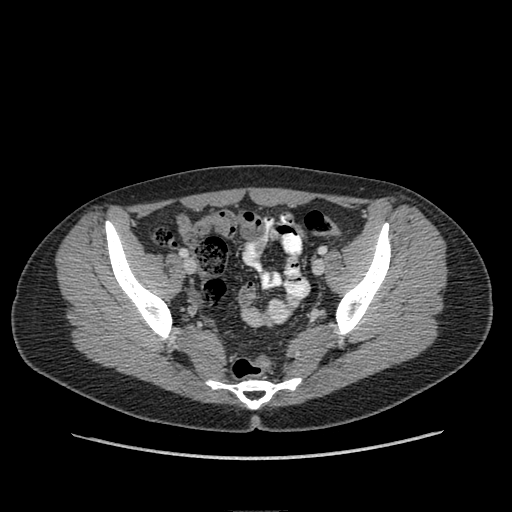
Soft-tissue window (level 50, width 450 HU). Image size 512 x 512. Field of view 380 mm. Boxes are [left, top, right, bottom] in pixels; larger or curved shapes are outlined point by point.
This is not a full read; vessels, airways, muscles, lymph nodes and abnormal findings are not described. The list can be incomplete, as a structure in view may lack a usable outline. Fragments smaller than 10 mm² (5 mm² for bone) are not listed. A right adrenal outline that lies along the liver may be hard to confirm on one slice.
Pediatric CT, axial slice, girl aged 15, IV and oral contrast given.
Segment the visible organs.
| Label | Position |
|---|---|
| Large intestine | [150, 226, 178, 249]; [194, 235, 228, 306]; [229, 355, 272, 381]; [301, 207, 339, 236]; about 22.4 cm² on this slice |
| Small intestine | outline 220,208 234,213 241,209 251,210 262,218 277,218 289,211 303,230 305,239 299,268 310,289 286,322 252,327 242,319 238,296 245,282 255,282 255,300 261,307 272,299 282,298 284,289 263,290 258,272 249,268 242,259 244,240 239,234 229,238 210,231 198,238 191,249 182,241 176,223 179,214 194,224; about 42.1 cm² on this slice |
| Skeleton | outline 107,221 113,225 118,234 129,268 134,277 144,288 159,297 169,310 171,327 167,337 164,339 146,323 137,307 115,278 107,247 105,231 105,223; outline 293,378 301,379 293,390 287,388 278,389 266,402 263,402 257,408 254,409 249,407 231,390 222,387 213,389 206,383 209,380 212,380 220,382 222,384 234,385 249,380 261,380 272,384 281,384 with a hole 253,389 262,389 266,393 263,397 258,400 251,401 242,392 244,390; outline 385,223 389,226 388,242 390,245 390,260 388,270 359,321 348,332 344,334 339,333 340,330 336,319 338,306 344,295 357,285 367,272 373,259 378,236 |
| Outer skin contour | outline 242,164 293,166 390,182 419,194 441,209 469,237 489,276 492,318 479,350 444,380 395,407 344,425 310,431 220,433 151,423 85,398 28,365 12,331 12,305 22,270 36,247 55,226 90,200 125,186 199,168 |